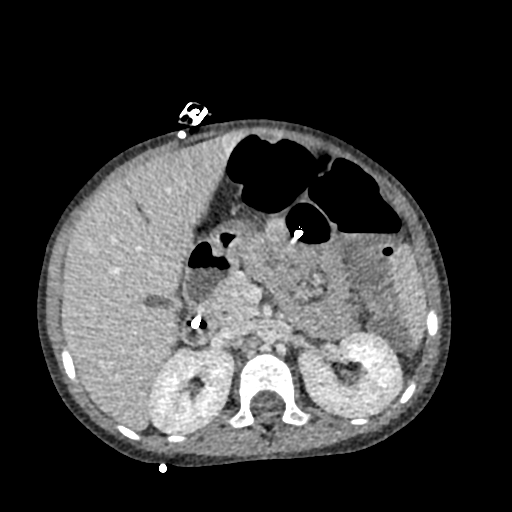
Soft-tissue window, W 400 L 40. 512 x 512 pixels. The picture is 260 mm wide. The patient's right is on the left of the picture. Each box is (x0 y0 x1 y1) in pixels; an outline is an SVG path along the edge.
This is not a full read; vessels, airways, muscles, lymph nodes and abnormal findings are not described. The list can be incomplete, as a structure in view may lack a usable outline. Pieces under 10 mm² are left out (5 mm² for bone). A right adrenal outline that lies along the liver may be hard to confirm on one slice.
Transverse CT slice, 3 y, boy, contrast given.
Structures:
| Label | Position |
|---|---|
| Spinal canal | (250 390 285 423) |
| Liver | outline M237 129L243 130L227 155L207 208L189 233L176 289L172 292L150 291L141 298L144 308L174 314L177 331L170 354L147 390V425L141 431L128 429L110 418L87 394L65 338L63 288L68 242L92 203L122 175L164 154Z; about 70.0 cm² on this slice |
| Gallbladder | (142 292 176 308); about 1.2 cm² on this slice |
| Spleen | outline M403 243L411 249L415 256L426 299L425 327L421 340L413 353L410 348L408 324L390 273V263L394 252Z; about 6.1 cm² on this slice |
| Stomach | (211 218 257 255); about 2.9 cm² on this slice |
| Pancreas | (214 270 253 327); about 4.2 cm² on this slice |
| Duodenum | outline M204 237L211 239L226 254L236 257L239 260V266L230 274L217 296L213 310V336L203 345L190 346L180 338V325L186 310L181 291L182 274L188 248L194 241Z; about 10.3 cm² on this slice |
| Small intestine | outline M303 199L324 215L337 235L343 251L347 285L363 316L359 331L337 341L309 338L294 330L268 292L244 270L240 261L239 251L244 240L264 228L266 217L283 214Z; about 27.8 cm² on this slice |
| Large intestine | outline M248 130L278 132L331 150L355 161L376 178L405 225L404 235L391 254L388 267L408 330L406 358L399 357L383 337L366 329L367 321L348 283L342 241L328 217L314 203L301 198L285 211L270 216L250 213L236 203L228 190L223 171L237 139Z; about 43.0 cm² on this slice |
| Right kidney | outline M180 348L222 350L231 357L232 371L226 400L215 417L196 431L170 434L158 428L149 418L147 395L160 368Z; about 15.0 cm² on this slice |
| Left kidney | outline M358 333L374 334L387 343L401 368L402 386L382 411L362 418H346L326 411L311 399L299 366V356L304 351L317 350L344 385L355 386L366 377L367 370L360 362L340 353L339 347L346 338Z; about 14.6 cm² on this slice |
| Skeleton | (62 351 75 378); (118 426 138 439); (168 435 183 441); outline M263 354H269L277 358L288 368L293 386L294 404L307 416L305 422L301 424L285 422L282 418L286 409V403L275 390L268 388L258 390L251 397L249 410L253 421L250 424L235 427L230 422L241 407L239 391L242 371L250 360Z; (400 384 414 402); (427 312 437 335) |
| Outer skin contour | outline M192 114L214 120H280L327 132L393 176L422 211L437 242L447 276L451 307L450 341L443 373L434 392L420 412L395 433L373 445L347 453L166 467L132 458L114 449L86 428L64 403L50 376L38 331V284L52 231L72 197L98 169L128 148L173 130Z |